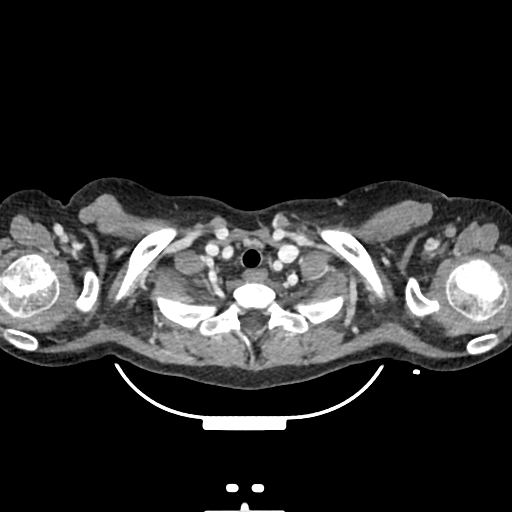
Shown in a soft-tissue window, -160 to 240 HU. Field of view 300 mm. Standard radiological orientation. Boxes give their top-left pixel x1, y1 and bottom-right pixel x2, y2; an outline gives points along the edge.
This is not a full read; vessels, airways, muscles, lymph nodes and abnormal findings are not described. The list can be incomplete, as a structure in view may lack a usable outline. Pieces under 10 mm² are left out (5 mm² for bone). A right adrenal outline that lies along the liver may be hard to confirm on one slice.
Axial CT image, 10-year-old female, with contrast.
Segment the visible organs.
Spinal canal: x1=241 y1=311 x2=265 y2=332
Esophagus: x1=242 y1=269 x2=267 y2=281
Skeleton: x1=1 y1=255 x2=55 y2=297; outline [1, 298, 6, 299, 7, 304, 13, 311, 21, 312, 22, 315, 14, 315, 7, 311, 1, 305]; x1=13 y1=330 x2=24 y2=335; x1=15 y1=339 x2=36 y2=349; x1=76 y1=272 x2=97 y2=310; outline [168, 228, 174, 232, 171, 240, 136, 276, 126, 292, 118, 297, 118, 293, 128, 270, 130, 257, 136, 246, 151, 233]; outline [246, 284, 266, 286, 274, 293, 273, 301, 291, 314, 297, 314, 300, 306, 338, 297, 341, 299, 341, 306, 332, 316, 322, 321, 315, 323, 307, 320, 304, 331, 292, 332, 281, 325, 270, 327, 268, 323, 271, 314, 267, 307, 239, 305, 237, 329, 207, 335, 200, 330, 199, 323, 187, 327, 169, 319, 158, 304, 158, 300, 164, 298, 191, 306, 210, 306, 213, 308, 212, 314, 215, 317, 237, 303, 234, 292]; outline [328, 230, 347, 233, 363, 247, 371, 260, 381, 284, 380, 293, 378, 293, 373, 288, 367, 279, 351, 263, 324, 239, 322, 234]; outline [411, 279, 413, 279, 417, 283, 419, 290, 424, 297, 429, 300, 434, 300, 437, 302, 438, 308, 436, 310, 422, 315, 418, 315, 411, 310, 406, 300, 406, 287]; outline [473, 260, 482, 260, 487, 263, 497, 274, 501, 286, 499, 295, 486, 309, 482, 306, 475, 295, 462, 290, 450, 278, 451, 274, 456, 268]; x1=468 y1=335 x2=492 y2=353; x1=475 y1=314 x2=484 y2=320
Outer skin contour: outline [101, 178, 124, 178, 165, 194, 207, 196, 249, 210, 285, 200, 334, 196, 384, 180, 403, 180, 451, 196, 494, 201, 510, 208, 511, 213, 510, 349, 452, 371, 433, 370, 407, 360, 392, 359, 359, 363, 306, 381, 264, 389, 235, 389, 201, 383, 155, 373, 116, 359, 95, 359, 50, 367, 1, 351, 1, 199, 20, 190, 38, 190, 63, 199]